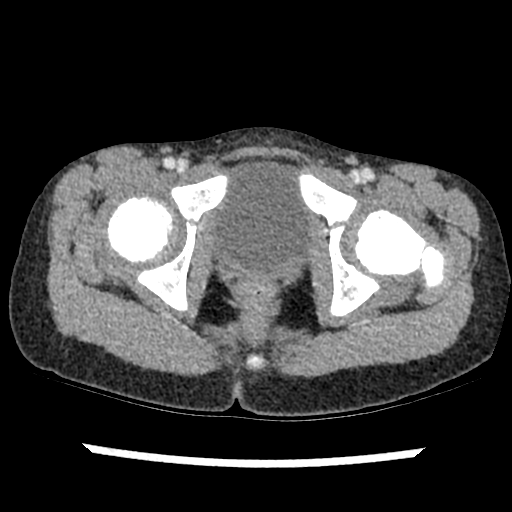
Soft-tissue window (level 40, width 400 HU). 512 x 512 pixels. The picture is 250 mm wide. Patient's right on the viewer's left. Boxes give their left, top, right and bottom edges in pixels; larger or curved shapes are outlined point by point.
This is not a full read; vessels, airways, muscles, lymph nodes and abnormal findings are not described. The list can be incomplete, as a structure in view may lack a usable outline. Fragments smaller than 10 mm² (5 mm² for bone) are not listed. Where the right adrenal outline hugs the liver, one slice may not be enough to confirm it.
CT, axial slice, female aged 4, with intravenous contrast.
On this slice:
Urinary bladder: outline (262, 161) (282, 163) (298, 170) (299, 192) (311, 236) (311, 252) (307, 261) (265, 276) (236, 269) (220, 260) (214, 252) (216, 230) (233, 169) (238, 164); 21.5 cm²
Rectum: outline (244, 279) (276, 280) (281, 287) (279, 315) (267, 341) (260, 348) (247, 344) (240, 333) (235, 284); 6.2 cm²
Right femoral head: outline (142, 195) (155, 198) (166, 206) (172, 218) (173, 228) (169, 241) (158, 254) (150, 259) (134, 262) (125, 259) (114, 250) (108, 238) (107, 226) (111, 215) (119, 205) (131, 197); 8.2 cm²
Left proximal femur: outline (379, 210) (390, 212) (403, 220) (428, 246) (439, 253) (443, 260) (443, 277) (436, 286) (428, 285) (421, 266) (408, 273) (378, 274) (360, 261) (356, 254) (358, 230) (367, 216); 9.9 cm²
Other bones: outline (187, 222) (194, 225) (196, 231) (194, 247) (186, 273) (185, 289) (187, 308) (178, 310) (167, 304) (157, 294) (140, 283) (138, 281) (138, 276) (143, 271) (162, 266) (179, 255) (185, 245) (187, 237); outline (218, 175) (222, 175) (226, 178) (225, 192) (221, 200) (214, 207) (203, 212) (196, 221) (192, 218) (187, 219) (181, 213) (172, 197) (172, 189) (178, 186) (180, 187) (195, 184); left=249, top=356, right=258, bottom=364; outline (303, 174) (312, 175) (326, 185) (352, 197) (356, 201) (355, 207) (346, 220) (335, 221) (330, 225) (324, 215) (316, 213) (306, 204) (300, 188) (300, 176); outline (338, 226) (343, 226) (339, 240) (340, 253) (343, 259) (359, 272) (372, 278) (379, 286) (377, 290) (355, 309) (341, 316) (334, 315) (330, 311) (333, 295) (333, 274) (329, 254) (330, 231)
Skin surface: outline (253, 127) (293, 130) (349, 150) (441, 168) (464, 178) (482, 193) (495, 214) (510, 258) (510, 300) (495, 343) (481, 364) (445, 384) (384, 405) (312, 417) (271, 417) (236, 409) (210, 412) (153, 405) (69, 381) (37, 367) (26, 358) (10, 322) (10, 280) (26, 220) (48, 181) (75, 159) (107, 146) (195, 140)